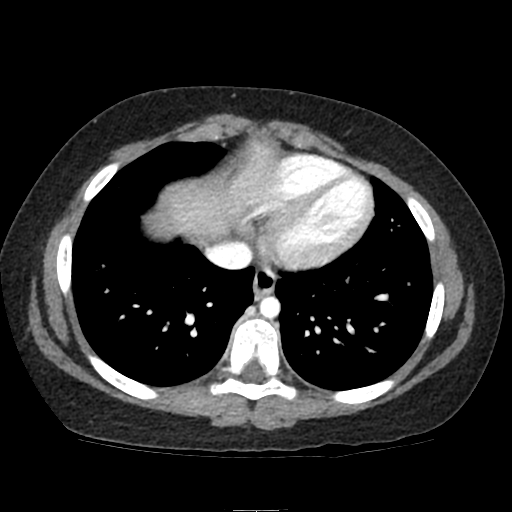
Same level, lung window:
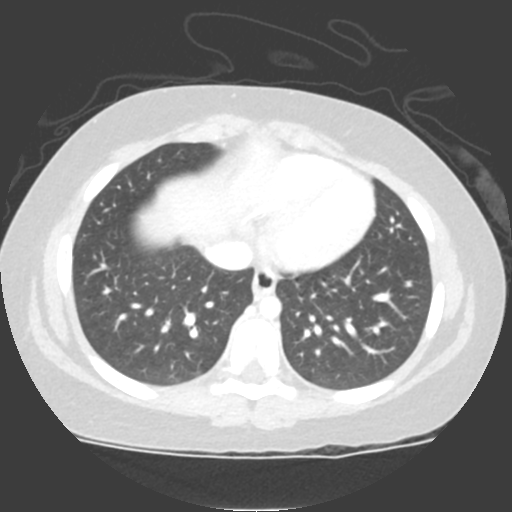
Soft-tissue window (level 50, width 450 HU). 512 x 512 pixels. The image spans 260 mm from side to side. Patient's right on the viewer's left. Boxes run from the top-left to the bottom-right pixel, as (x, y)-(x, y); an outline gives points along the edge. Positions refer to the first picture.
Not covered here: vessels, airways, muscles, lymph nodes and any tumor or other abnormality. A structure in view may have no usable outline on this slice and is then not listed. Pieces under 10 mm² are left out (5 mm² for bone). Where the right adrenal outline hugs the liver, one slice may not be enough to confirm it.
CT, axial slice, 4 y, male, contrast-enhanced.
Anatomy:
[{"structure": "right lung", "location": ["outline (169, 142) (206, 142) (221, 149) (222, 153) (212, 165) (198, 173) (163, 182) (151, 202) (137, 214) (135, 231) (138, 237) (152, 247) (171, 246) (176, 242) (191, 246) (208, 262) (223, 270) (251, 268) (253, 298) (234, 321) (225, 348) (210, 369) (188, 381) (154, 385) (115, 369) (86, 338) (74, 300) (72, 249) (82, 219) (100, 191) (123, 168) with a hole (185, 309) (196, 315) (194, 324) (198, 335) (195, 338) (189, 335) (190, 329) (183, 323)"], "area": "area 66.1 cm²"},
{"structure": "liver", "location": ["outline (197, 179) (229, 181) (226, 194) (229, 235) (205, 244) (194, 243) (181, 234) (167, 239) (153, 237) (144, 223) (144, 216) (154, 210) (162, 192) (177, 182)", "outline (258, 139) (268, 140) (276, 143) (279, 147) (279, 150) (254, 159) (244, 165) (240, 165) (240, 158) (246, 145) (252, 140)"], "area": "area 13.0 cm²"},
{"structure": "heart", "location": ["outline (284, 152) (304, 152) (334, 160) (362, 176) (371, 189) (373, 210) (363, 232) (348, 248) (323, 265) (303, 269) (274, 265) (255, 253) (240, 238) (230, 221) (228, 193) (234, 176) (257, 160)"], "area": "area 34.3 cm²"},
{"structure": "vertebral canal", "location": ["(242, 360)-(264, 382)"]},
{"structure": "esophagus", "location": ["(253, 268)-(275, 295)"], "area": "area 1.3 cm²"},
{"structure": "left lung", "location": ["outline (374, 179) (402, 200) (425, 239) (431, 271) (431, 300) (415, 348) (394, 371) (367, 385) (330, 389) (305, 379) (286, 358) (280, 330) (282, 302) (276, 294) (276, 284) (284, 274) (297, 276) (331, 264) (362, 239) (376, 215) with a hole (382, 291) (390, 294) (393, 308) (387, 302) (373, 299) with a hole (347, 317) (352, 319) (356, 329) (354, 336) (343, 325) with a hole (382, 319) (388, 324) (375, 334) (370, 328)"], "area": "area 49.5 cm²"},
{"structure": "bone", "location": ["(56, 236)-(71, 292)", "outline (113, 164) (116, 164) (117, 167) (112, 176) (91, 198) (86, 200) (84, 198) (84, 194) (90, 182) (100, 171) (107, 166)", "outline (90, 357) (94, 357) (100, 360) (118, 373) (152, 390) (156, 394) (155, 397) (147, 399) (139, 398) (116, 387) (105, 379) (96, 370)", "outline (230, 378) (245, 384) (252, 383) (257, 385) (262, 385) (272, 378) (274, 378) (282, 384) (292, 388) (295, 391) (295, 395) (289, 399) (275, 393) (265, 395) (257, 399) (251, 399) (235, 392) (215, 394) (212, 393) (211, 387) (213, 385) (222, 384)", "(229, 319)-(278, 375)", "outline (385, 381) (392, 382) (390, 387) (378, 396) (364, 402) (350, 404) (338, 401) (334, 397) (339, 392) (362, 388)", "outline (410, 198) (414, 199) (420, 204) (429, 216) (434, 229) (433, 239) (431, 240) (426, 236) (414, 217) (408, 205) (408, 200)", "outline (439, 284) (443, 286) (444, 290) (443, 309) (437, 328) (433, 334) (429, 336) (427, 335) (426, 325) (434, 291)"]},
{"structure": "body surface (skin)", "location": ["outline (187, 86) (286, 89) (360, 106) (388, 118) (414, 135) (458, 180) (491, 233) (501, 261) (505, 295) (497, 337) (487, 363) (465, 401) (447, 420) (427, 432) (386, 443) (326, 446) (299, 451) (217, 452) (137, 447) (93, 439) (69, 428) (51, 408) (22, 358) (1, 299) (1, 238) (43, 170) (87, 122) (110, 106) (137, 94)"]}]